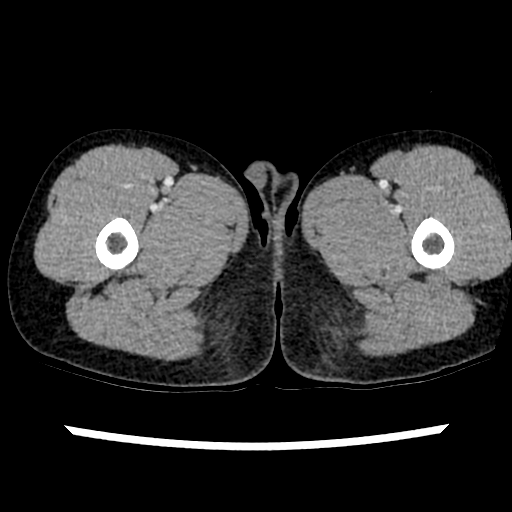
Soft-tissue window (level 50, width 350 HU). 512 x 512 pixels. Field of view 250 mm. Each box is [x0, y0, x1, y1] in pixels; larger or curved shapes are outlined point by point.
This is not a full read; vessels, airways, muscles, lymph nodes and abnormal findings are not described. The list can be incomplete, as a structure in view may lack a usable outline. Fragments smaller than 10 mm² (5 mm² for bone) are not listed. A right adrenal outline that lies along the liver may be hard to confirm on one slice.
Pediatric CT, axial slice, 8 y, male, contrast-enhanced.
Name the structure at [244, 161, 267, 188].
Gonad.
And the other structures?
- Bone: [95, 217, 138, 269]; [411, 217, 454, 268]
- Body surface (skin): outline 108,129 146,130 180,138 202,148 236,172 245,170 254,158 268,158 274,165 300,177 312,174 344,149 383,134 441,130 467,138 490,158 510,210 510,300 495,341 487,352 466,363 422,377 366,385 314,381 275,361 255,377 234,385 166,387 106,377 39,353 18,331 8,302 6,271 14,238 32,194 52,160 73,141